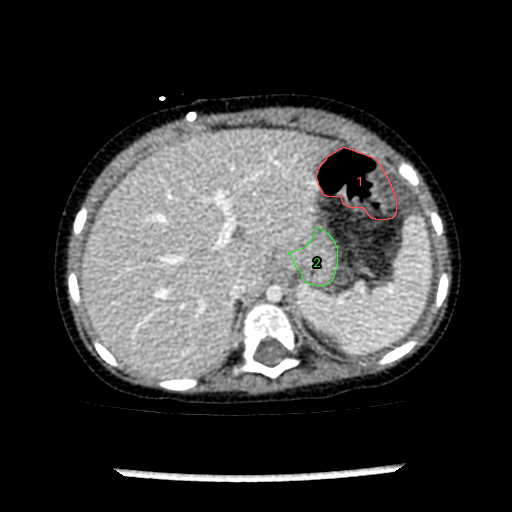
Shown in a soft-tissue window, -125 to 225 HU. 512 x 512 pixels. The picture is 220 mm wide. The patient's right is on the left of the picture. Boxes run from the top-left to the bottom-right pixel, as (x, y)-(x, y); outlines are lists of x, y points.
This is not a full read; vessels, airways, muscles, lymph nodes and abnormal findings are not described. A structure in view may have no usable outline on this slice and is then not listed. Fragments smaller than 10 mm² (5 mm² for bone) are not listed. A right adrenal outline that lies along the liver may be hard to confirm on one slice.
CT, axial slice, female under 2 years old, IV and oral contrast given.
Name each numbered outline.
1: large intestine
2: stomach
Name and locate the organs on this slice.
- Liver: outline (248, 128) (288, 130) (343, 142) (321, 161) (315, 171) (317, 201) (311, 235) (300, 247) (273, 258) (271, 277) (258, 293) (235, 300) (230, 320) (229, 349) (218, 364) (189, 377) (154, 378) (136, 373) (121, 361) (101, 335) (82, 295) (81, 259) (96, 214) (116, 183) (155, 150) (201, 133)
- Spinal canal: (255, 339)-(285, 367)
- Esophagus: (273, 253)-(296, 283)
- Stomach: (288, 227)-(337, 285)
- Spleen: outline (411, 215) (421, 217) (425, 223) (431, 256) (430, 284) (421, 312) (411, 329) (389, 345) (366, 354) (346, 351) (334, 338) (305, 318) (297, 300) (298, 284) (304, 283) (344, 300) (366, 296) (374, 288) (388, 285) (393, 279) (394, 258) (401, 247) (402, 226)
- Large intestine: outline (342, 147) (371, 156) (379, 162) (396, 199) (396, 212) (392, 218) (372, 218) (362, 207) (349, 207) (342, 203) (339, 196) (322, 194) (316, 172) (328, 155)
- Bones: (70, 276)-(77, 299); (76, 210)-(85, 231); (97, 345)-(113, 363); (161, 379)-(195, 390); outline (261, 305) (270, 305) (279, 309) (285, 316) (292, 333) (293, 347) (291, 349) (286, 347) (276, 337) (267, 336) (259, 340) (252, 355) (252, 359) (255, 362) (267, 368) (275, 368) (285, 359) (297, 361) (295, 365) (284, 369) (276, 377) (271, 377) (259, 371) (247, 371) (243, 369) (247, 363) (245, 357) (245, 339) (247, 337) (244, 332) (245, 321) (248, 314) (255, 307); (380, 342)-(414, 363); (400, 165)-(417, 184); (432, 214)-(441, 231); (438, 277)-(446, 301)
- Skin surface: outline (269, 95) (315, 96) (356, 108) (393, 131) (423, 161) (447, 202) (459, 244) (459, 287) (445, 330) (426, 356) (400, 377) (382, 385) (352, 389) (320, 399) (189, 403) (171, 398) (139, 397) (110, 386) (92, 371) (76, 350) (62, 319) (54, 284) (58, 229) (76, 181) (94, 155) (112, 137) (149, 114) (208, 100) (228, 101)